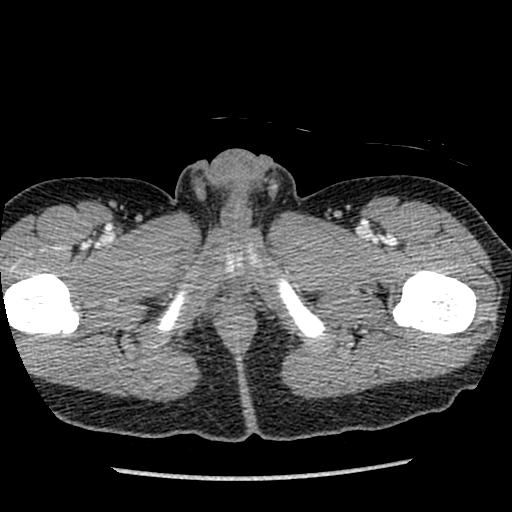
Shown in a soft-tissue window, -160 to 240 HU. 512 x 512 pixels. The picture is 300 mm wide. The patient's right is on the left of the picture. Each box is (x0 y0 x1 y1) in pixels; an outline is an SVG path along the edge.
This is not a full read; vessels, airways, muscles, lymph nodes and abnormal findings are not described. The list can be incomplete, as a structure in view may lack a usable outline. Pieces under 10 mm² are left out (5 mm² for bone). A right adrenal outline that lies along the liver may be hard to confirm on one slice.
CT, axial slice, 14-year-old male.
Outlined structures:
| Structure | Location |
|---|---|
| Rectum | (227 334 245 349) |
| Right proximal femur | outline M43 274L55 276L67 288L70 305L78 316V324L73 331L68 333L38 332L17 329L11 324L4 299L7 290L19 282Z |
| Left proximal femur | outline M424 271L453 278L472 291L475 297V308L472 319L465 329L459 332H440L398 323L393 311L401 299L402 289L411 277Z |
| Other bones | outline M180 293H182L181 295L183 299L179 307L176 319L170 329H160L159 326L161 324L162 318Z; outline M283 280L291 287V289L298 297L301 304L322 323L324 329L317 335L313 337L305 335L295 323L294 318L290 315L286 304L280 296V284Z |
| Outer skin contour | outline M231 149L247 150L271 158L306 193L355 178L411 175L437 180L464 196L511 248L510 298L495 345L478 380L437 413L377 431H354L296 441L247 439L226 442L192 435L144 439L82 429L62 420L30 376L1 303V214L6 205L26 188L58 178L121 177L169 188L191 164Z |